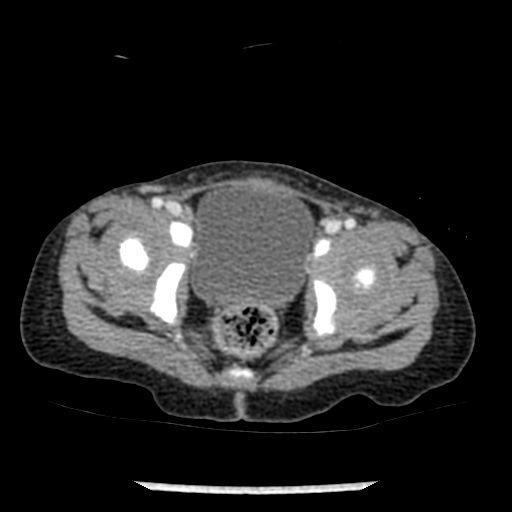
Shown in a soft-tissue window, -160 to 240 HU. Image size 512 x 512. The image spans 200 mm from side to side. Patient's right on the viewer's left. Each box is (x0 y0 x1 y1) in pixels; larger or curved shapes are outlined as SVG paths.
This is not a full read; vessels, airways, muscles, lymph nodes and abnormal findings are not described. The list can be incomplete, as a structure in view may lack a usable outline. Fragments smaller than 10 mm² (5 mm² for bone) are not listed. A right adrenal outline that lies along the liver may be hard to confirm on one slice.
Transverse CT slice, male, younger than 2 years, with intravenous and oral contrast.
Anatomy:
Bladder: outline M223 187L278 191L298 199L309 212L312 232L305 275L299 290L290 299L283 302H213L195 293L191 271L197 250L198 208L208 193Z
Rectum: outline M237 303L264 305L277 318L278 331L272 344L261 355L252 359H237L224 353L212 337V323L215 317L228 306Z
Head of the right femur: outline M128 238L136 239L147 256V264L143 269H136L130 267L124 264L121 259L120 247L123 241Z
Head of the left femur: (356 268 375 286)
Remaining bones: outline M172 263H181L183 264L184 269L175 289L176 314L173 321L168 322L152 311L151 306L154 302V293L157 281L165 269Z; (170 222 191 246); outline M316 280L322 281L328 285L335 295V309L331 315L333 330L330 333L325 332L319 334L314 327V322L318 311L317 297L314 288V282Z; (315 240 329 256)
Body surface (skin): outline M225 160L265 161L299 168L379 202L412 222L451 263L471 307L474 341L471 353L458 374L444 385L404 405L389 406L354 399L296 423H223L177 417L164 411L146 393L132 385L65 373L34 359L22 339L20 311L32 266L52 229L85 202L114 188Z